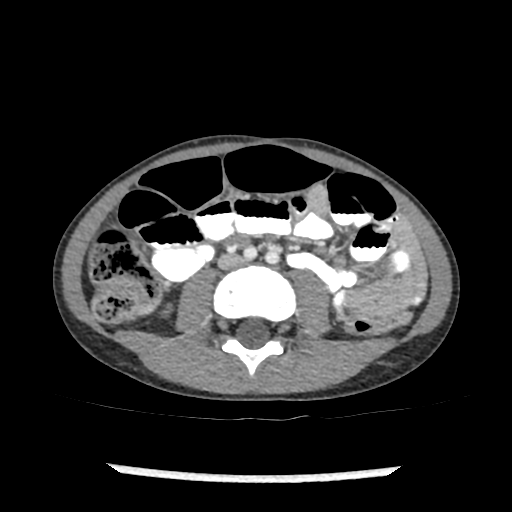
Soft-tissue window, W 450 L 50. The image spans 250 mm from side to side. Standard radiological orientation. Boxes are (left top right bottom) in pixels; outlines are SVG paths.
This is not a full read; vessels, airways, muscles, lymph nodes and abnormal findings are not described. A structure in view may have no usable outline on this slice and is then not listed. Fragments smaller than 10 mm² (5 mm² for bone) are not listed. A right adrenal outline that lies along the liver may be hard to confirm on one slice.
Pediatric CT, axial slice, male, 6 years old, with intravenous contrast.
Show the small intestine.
Outline M339 169L353 170L379 180L400 206L421 247L427 267V294L419 305L391 313L343 316L336 311L330 288L315 272L288 265V254L306 252L325 262L347 266L352 235L349 226L338 225L332 237L321 240L278 233H232L216 245L213 256L202 268L181 281H172L154 267L150 246L116 219V208L122 196L132 188L155 193L192 214L230 198L300 196L324 183Z.
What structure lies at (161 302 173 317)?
Right kidney.
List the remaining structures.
Large intestine: outline M111 227H120L135 235L148 262L164 282L163 296L152 312L120 325L101 322L90 307V254L99 235Z; outline M260 142L287 145L331 164L334 170L324 181L302 193L258 194L228 187L220 196L194 211H187L136 183L142 172L159 164L218 155Z; (346 312 413 335)
Bones: outline M249 266L266 267L287 281L295 296V310L288 317L278 321L258 315L232 318L223 316L215 310L214 294L220 283L240 268Z; outline M229 339H235L245 348L252 350L261 348L269 341H277L279 342L283 351L280 354H271L264 358L256 366L254 372L250 374L247 366L236 354L226 352L222 349V346Z
Skin surface: outline M221 133L311 138L313 142L355 157L422 204L447 239L459 278L458 302L451 325L439 346L425 361L389 383L343 397L313 401H222L178 395L142 383L101 362L76 341L62 319L53 286L56 251L71 221L93 196L125 172L174 146L220 136Z